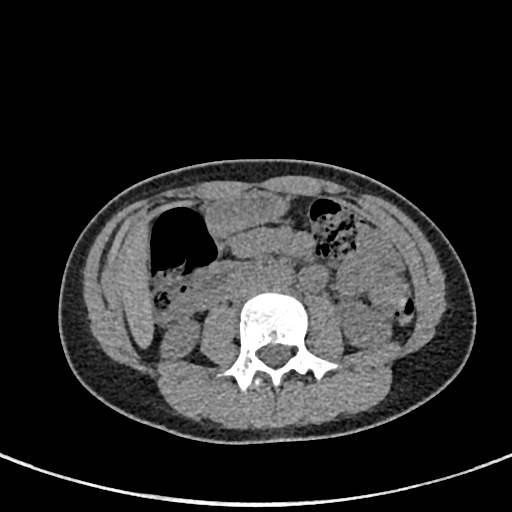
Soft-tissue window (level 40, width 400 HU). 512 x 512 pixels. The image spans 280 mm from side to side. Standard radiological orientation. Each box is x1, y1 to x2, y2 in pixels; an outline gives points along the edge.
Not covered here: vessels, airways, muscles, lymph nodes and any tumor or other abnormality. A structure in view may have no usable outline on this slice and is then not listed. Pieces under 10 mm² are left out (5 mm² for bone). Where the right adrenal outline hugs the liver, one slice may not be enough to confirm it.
Transverse CT slice, girl, 13 years old.
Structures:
- Liver: outline [143, 221, 146, 223, 143, 271, 153, 322, 152, 336, 145, 348, 138, 344, 131, 331, 122, 305, 120, 292, 120, 272, 124, 251, 130, 237]
- Stomach: outline [243, 192, 272, 192, 280, 194, 287, 200, 287, 208, 281, 215, 273, 219, 252, 225, 231, 235, 221, 237, 215, 234, 208, 224, 208, 206, 212, 202, 224, 200]
- Duodenum: outline [260, 261, 277, 261, 279, 263, 271, 272, 245, 283, 220, 301, 208, 307, 197, 309, 192, 304, 192, 292, 196, 282, 210, 269, 223, 264]
- Small intestine: outline [264, 225, 292, 225, 306, 230, 312, 239, 312, 255, 331, 264, 345, 264, 362, 257, 372, 248, 376, 230, 381, 228, 406, 266, 407, 290, 398, 304, 381, 308, 360, 295, 341, 296, 329, 287, 317, 292, 303, 288, 298, 282, 296, 262, 290, 256, 242, 258, 230, 253, 227, 246, 230, 237]
- Large intestine: outline [176, 205, 194, 206, 203, 214, 209, 230, 221, 245, 222, 257, 193, 282, 189, 299, 195, 313, 178, 317, 160, 328, 155, 324, 148, 288, 147, 239, 156, 217]; outline [318, 195, 337, 200, 369, 223, 373, 232, 369, 246, 363, 254, 343, 262, 331, 261, 315, 254, 315, 240, 308, 221, 307, 208, 311, 200]; outline [409, 292, 411, 292, 415, 303, 414, 316, 410, 322, 404, 325, 397, 325, 386, 312, 392, 311, 397, 308, 405, 300]
- Right kidney: outline [182, 318, 193, 319, 200, 323, 201, 331, 199, 338, 191, 350, 182, 357, 176, 359, 165, 359, 162, 357, 160, 352, 162, 339, 170, 325]
- Left kidney: outline [351, 298, 371, 304, 389, 319, 392, 331, 391, 338, 387, 342, 375, 347, 363, 348, 356, 347, 347, 340, 334, 315, 333, 307, 336, 303]
- Bones: outline [266, 293, 289, 296, 300, 303, 307, 322, 303, 337, 306, 350, 317, 358, 335, 364, 335, 367, 326, 370, 319, 378, 311, 368, 304, 373, 291, 368, 280, 376, 276, 385, 267, 372, 256, 370, 244, 390, 234, 375, 225, 373, 240, 354, 240, 322, 244, 305, 252, 298] with a hole [273, 341, 296, 345, 299, 348, 297, 354, 277, 370, 269, 368, 254, 355, 260, 346]
- Skin surface: outline [250, 158, 309, 160, 359, 172, 405, 197, 444, 234, 467, 274, 475, 303, 476, 328, 466, 362, 439, 393, 400, 417, 347, 435, 303, 441, 221, 444, 181, 437, 131, 419, 104, 404, 78, 380, 62, 348, 58, 303, 68, 257, 86, 225, 112, 198, 146, 178, 204, 162]